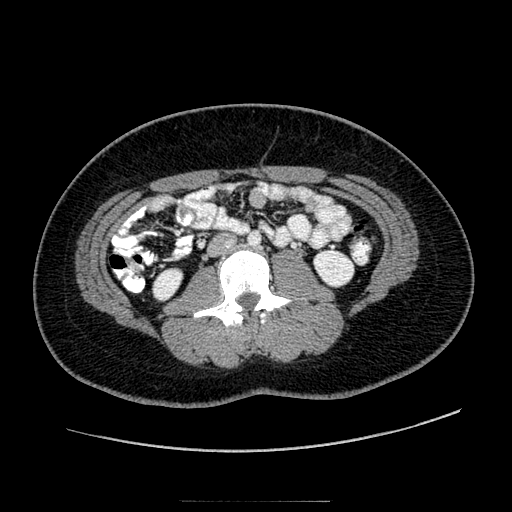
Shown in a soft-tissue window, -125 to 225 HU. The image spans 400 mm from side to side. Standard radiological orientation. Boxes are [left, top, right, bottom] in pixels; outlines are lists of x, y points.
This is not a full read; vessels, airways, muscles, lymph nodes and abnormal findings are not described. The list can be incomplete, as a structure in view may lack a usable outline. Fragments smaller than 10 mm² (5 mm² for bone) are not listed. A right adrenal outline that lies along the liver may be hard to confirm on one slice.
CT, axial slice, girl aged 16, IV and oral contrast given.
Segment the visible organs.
- Spinal canal: outline 248,292 255,293 259,297 257,303 250,308 243,307 239,304 237,300 241,294
- Small intestine: outline 254,179 287,187 302,185 332,197 336,204 347,209 351,217 348,233 342,240 330,241 318,248 298,239 277,248 259,228 241,234 177,225 174,223 177,207 174,203 159,212 146,213 128,229 132,234 148,230 161,232 159,236 149,236 139,242 158,255 155,262 148,265 138,249 125,254 111,243 116,230 134,212 162,193 181,198 209,185; outline 189,234 193,236 193,249 190,255 178,261 165,261 163,259 171,255 177,239
- Large intestine: outline 112,250 119,252 125,256 129,256 135,252 138,252 141,255 143,263 142,272 144,278 144,286 142,290 138,292 132,292 125,288 116,278 110,269 107,261 108,254; outline 357,224 361,225 375,238 375,241 371,246 369,261 366,265 359,265 355,263 350,255 349,242 352,236 352,227
- Right kidney: outline 169,268 180,269 182,272 182,278 175,292 169,298 160,301 154,297 152,293 152,288 156,278 160,273
- Left kidney: outline 328,250 334,250 344,254 353,264 353,274 351,278 342,285 331,286 327,284 314,267 314,257 318,253
- Bones: outline 241,250 251,251 263,257 269,269 268,289 274,295 283,297 287,301 270,310 265,308 257,310 255,307 261,296 255,291 248,290 235,298 235,302 242,308 238,312 242,317 240,322 234,321 226,325 220,318 213,315 195,317 196,312 215,307 223,301 224,296 219,274 221,263
- Skin surface: outline 223,104 283,104 338,116 386,140 436,186 465,233 473,261 473,294 469,309 457,334 437,356 403,377 350,397 304,399 260,394 195,409 129,401 79,381 59,365 40,333 32,293 38,248 58,200 88,161 126,132 169,114